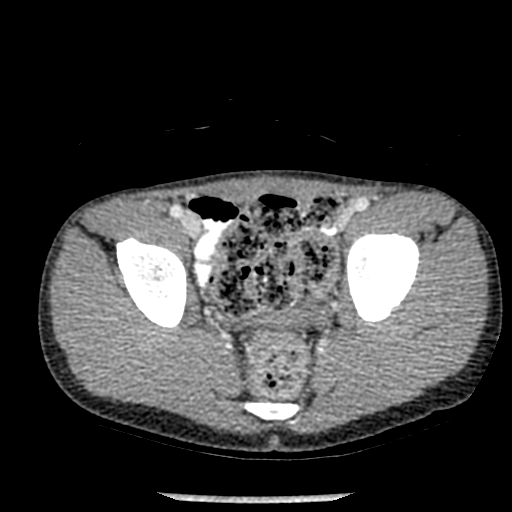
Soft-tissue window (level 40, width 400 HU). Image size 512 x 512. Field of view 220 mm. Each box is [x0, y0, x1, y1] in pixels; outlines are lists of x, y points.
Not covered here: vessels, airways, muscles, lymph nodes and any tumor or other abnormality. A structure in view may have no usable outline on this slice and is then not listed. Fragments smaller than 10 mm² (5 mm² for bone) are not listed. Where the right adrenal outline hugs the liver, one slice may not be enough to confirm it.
Axial CT, 5-year-old boy, IV and oral contrast given.
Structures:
- Small intestine: outline 196,193 227,198 241,206 237,217 219,241 211,284 206,292 201,291 198,287 193,267 194,246 202,234 204,225 200,217 186,207 187,201
- Large intestine: outline 262,190 299,197 334,194 343,200 335,226 340,251 339,280 325,317 311,329 266,324 230,330 222,325 209,306 220,244 247,201
- Rectum: outline 266,328 296,330 302,334 308,345 309,376 303,389 294,399 263,400 253,397 246,390 244,341 252,331
- Bones: outline 131,237 140,243 171,252 183,266 186,299 182,316 174,327 164,327 149,319 138,308 126,287 118,263 117,244; [245, 402, 298, 419]; outline 388,234 409,238 416,245 419,254 416,278 389,315 380,320 368,321 358,314 350,293 347,279 348,255 360,240
- Skin surface: outline 246,170 307,170 422,184 448,194 476,216 489,234 495,250 502,314 488,361 462,401 397,429 330,449 304,453 246,453 183,443 113,423 84,410 61,390 44,360 37,306 48,251 67,218 90,200 119,190